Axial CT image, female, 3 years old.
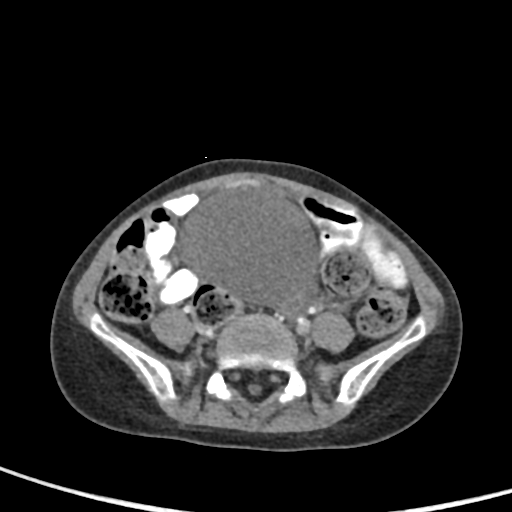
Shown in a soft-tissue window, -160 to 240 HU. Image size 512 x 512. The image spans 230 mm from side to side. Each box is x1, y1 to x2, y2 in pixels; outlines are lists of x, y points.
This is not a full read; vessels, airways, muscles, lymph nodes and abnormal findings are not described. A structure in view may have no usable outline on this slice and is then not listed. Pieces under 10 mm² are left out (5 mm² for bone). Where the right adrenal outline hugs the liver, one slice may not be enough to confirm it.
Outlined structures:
- Small intestine: outline [244, 178, 262, 179, 264, 185, 261, 187, 244, 184, 214, 191, 200, 199, 185, 216, 179, 231, 177, 253, 199, 278, 187, 299, 159, 309, 145, 247, 148, 229, 146, 210, 154, 204, 183, 194]; outline [303, 193, 347, 208, 370, 221, 402, 259, 407, 270, 410, 289, 404, 290, 388, 284, 376, 285, 372, 264, 361, 249, 340, 247, 331, 250, 321, 259, 320, 241, 316, 229, 297, 201]
- Large intestine: outline [138, 216, 142, 216, 146, 221, 144, 253, 153, 282, 156, 310, 146, 321, 135, 324, 119, 323, 110, 319, 100, 309, 98, 291, 108, 273, 108, 262, 114, 243]; outline [205, 279, 212, 280, 246, 302, 246, 307, 241, 314, 215, 329, 205, 329, 198, 326, 190, 315, 190, 298, 197, 284]; outline [339, 249, 358, 250, 365, 256, 373, 272, 375, 288, 388, 286, 404, 292, 408, 301, 408, 312, 405, 321, 397, 329, 379, 338, 362, 336, 355, 325, 358, 306, 354, 302, 338, 301, 326, 292, 321, 282, 320, 269, 326, 257]
- Urinary bladder: outline [244, 187, 273, 192, 292, 202, 305, 215, 315, 235, 317, 263, 313, 277, 306, 289, 288, 302, 264, 305, 247, 299, 192, 267, 180, 252, 183, 226, 195, 207, 209, 196]
- Bones: outline [96, 315, 102, 323, 118, 338, 158, 361, 166, 368, 169, 373, 173, 391, 173, 394, 170, 397, 163, 397, 159, 395, 153, 389, 143, 372, 134, 361, 115, 344, 106, 341, 93, 329, 92, 318]; x1=208 y1=374 x2=229 y2=398; x1=224 y1=360 x2=236 y2=366; outline [275, 361, 289, 362, 291, 364, 303, 381, 304, 390, 301, 394, 287, 400, 282, 400, 281, 397, 290, 379, 290, 374, 287, 370, 275, 366, 273, 364]; outline [417, 319, 420, 319, 423, 322, 423, 334, 389, 356, 375, 371, 354, 400, 349, 403, 340, 401, 340, 390, 342, 381, 346, 374, 353, 367, 390, 348, 400, 341, 407, 333, 410, 323]
- Skin surface: outline [232, 158, 296, 164, 332, 178, 399, 226, 430, 256, 450, 282, 461, 313, 462, 334, 457, 365, 438, 400, 404, 430, 358, 447, 303, 451, 224, 449, 133, 435, 104, 427, 77, 411, 62, 393, 51, 361, 50, 332, 56, 300, 77, 258, 112, 220, 162, 181, 198, 164]